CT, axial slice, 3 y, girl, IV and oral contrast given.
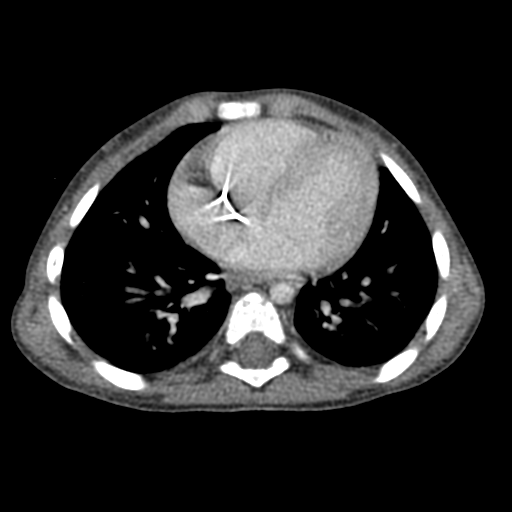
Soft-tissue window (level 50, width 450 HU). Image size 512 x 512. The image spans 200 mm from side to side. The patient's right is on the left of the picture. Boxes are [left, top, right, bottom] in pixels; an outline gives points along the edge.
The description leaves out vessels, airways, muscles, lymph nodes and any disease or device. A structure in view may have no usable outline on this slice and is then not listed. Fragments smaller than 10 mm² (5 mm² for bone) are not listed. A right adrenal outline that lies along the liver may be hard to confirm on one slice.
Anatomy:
- Vertebral canal: [236, 337, 272, 365]
- Right lung: outline 204,123 217,127 198,139 173,168 165,188 165,206 169,220 183,242 216,267 204,274 205,283 179,298 179,307 189,313 193,308 206,304 214,295 216,284 222,282 229,295 227,310 216,331 194,353 156,371 131,371 96,352 71,322 62,302 64,255 97,197 119,172 179,128 with a hole 156,273 172,286 173,292 166,298 150,294 141,306 125,305 124,300 129,295 122,288 135,285 151,291 157,286 152,277 with a hole 170,301 174,303 171,309 180,315 172,346 165,341 167,324 158,322 149,310 163,308
- Left lung: outline 383,169 413,203 427,229 437,275 435,292 427,313 402,348 377,363 345,365 319,352 305,340 294,324 296,303 300,291 308,284 314,287 320,280 331,279 337,273 343,280 348,278 345,266 364,242 374,221 with a hole 364,275 372,279 365,291 373,300 357,309 340,307 337,303 340,297 358,298 359,281 with a hole 323,298 341,313 343,320 337,332 323,329 323,318 315,316 313,310
- Heart: outline 268,118 301,119 344,132 365,148 375,164 377,195 367,229 353,253 337,268 323,275 276,276 255,273 216,260 190,244 170,216 169,185 185,155 219,130
- Esophagus: [241, 274, 268, 289]
- Bone: [46, 246, 63, 281]; [48, 297, 70, 341]; [69, 186, 97, 225]; outline 101,361 121,370 135,374 139,378 143,386 140,389 127,389 117,386 106,379 97,370 96,364; [220, 103, 258, 118]; outline 278,358 284,358 287,363 287,367 280,373 266,380 259,386 253,385 234,375 226,373 221,369 221,367 224,364 234,362 242,369 266,370 271,367 274,361; [227, 293, 283, 343]; [295, 348, 308, 362]; [377, 350, 416, 382]; outline 382,156 390,158 406,174 417,191 419,196 418,201 413,199 406,192 390,171; [426, 297, 445, 338]; [432, 232, 449, 276]
- Body surface (skin): outline 258,88 293,88 342,102 386,128 419,163 463,237 483,286 481,317 459,356 440,373 414,387 357,405 323,411 146,411 79,393 37,369 18,345 12,316 36,241 74,175 113,136 165,104 200,92